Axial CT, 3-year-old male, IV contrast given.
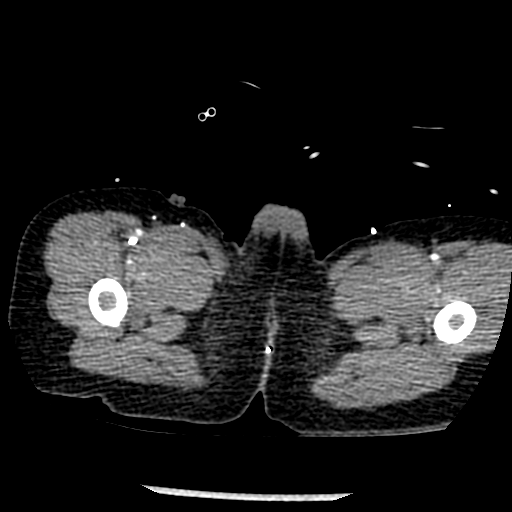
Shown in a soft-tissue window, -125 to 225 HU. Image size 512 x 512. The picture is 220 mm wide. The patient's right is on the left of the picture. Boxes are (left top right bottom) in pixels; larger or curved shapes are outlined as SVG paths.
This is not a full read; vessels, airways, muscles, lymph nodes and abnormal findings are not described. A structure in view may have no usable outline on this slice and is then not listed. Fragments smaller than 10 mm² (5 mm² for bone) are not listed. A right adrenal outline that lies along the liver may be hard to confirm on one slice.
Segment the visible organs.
[{"structure": "gonads (testes)", "location": ["(262 218 277 237)", "(291 222 304 238)"]},
{"structure": "bones", "location": ["outline M104 278L114 279L126 294L127 309L117 326L103 324L98 321L89 307L88 297L90 290L95 283Z", "outline M452 301H462L469 304L476 315L475 323L471 331L457 343H448L441 340L437 336L433 326L437 314Z"]},
{"structure": "skin surface", "location": ["outline M114 186L148 188L182 198L205 212L230 234L243 231L267 206H288L301 215L313 240L322 248L335 247L381 226L407 219L469 214L501 220L510 225V305L492 352L472 391L448 422L431 431L369 437L308 436L284 427L259 409L249 410L232 421L214 426L126 417L95 401L58 396L42 389L20 354L9 311L19 245L35 215L66 194Z"]}]